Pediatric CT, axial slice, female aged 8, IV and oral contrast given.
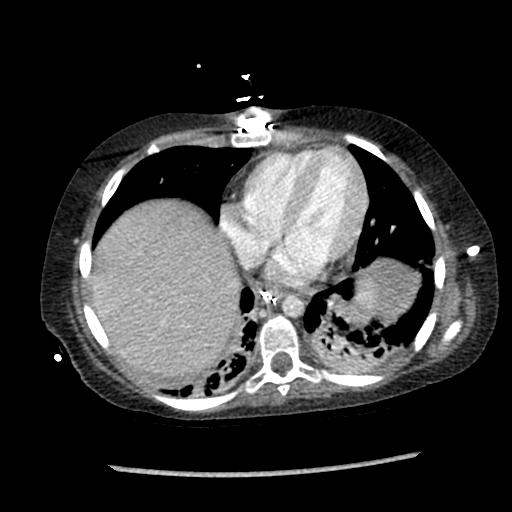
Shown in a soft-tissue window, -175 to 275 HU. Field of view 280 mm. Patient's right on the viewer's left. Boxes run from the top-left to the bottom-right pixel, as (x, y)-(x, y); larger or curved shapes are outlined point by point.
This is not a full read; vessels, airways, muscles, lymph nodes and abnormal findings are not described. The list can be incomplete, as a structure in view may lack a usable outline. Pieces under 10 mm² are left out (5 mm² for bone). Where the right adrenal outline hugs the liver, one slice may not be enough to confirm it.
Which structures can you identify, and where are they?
Liver at outline (160, 199) (181, 202) (196, 210) (210, 224) (227, 249) (239, 281) (235, 325) (224, 347) (204, 369) (179, 376) (150, 375) (131, 366) (110, 340) (92, 290) (94, 253) (103, 236) (129, 209); (354, 278)-(374, 305). Right lung: outline (177, 146) (246, 148) (249, 151) (247, 160) (229, 178) (221, 192) (217, 216) (181, 195) (146, 197) (124, 209) (96, 238) (94, 234) (100, 215) (127, 174) (145, 158). The heart is at outline (324, 142) (344, 145) (365, 180) (367, 210) (351, 261) (329, 282) (302, 291) (254, 281) (240, 266) (220, 224) (220, 205) (227, 185) (253, 157) (269, 148). The esophagus is at (258, 289)-(282, 309). The spinal canal is at (270, 352)-(292, 372). Left lung at (334, 280)-(351, 297); outline (351, 146) (365, 150) (383, 161) (409, 191) (431, 234) (431, 256) (418, 259) (414, 265) (391, 255) (379, 254) (366, 264) (356, 264) (358, 241) (370, 206) (370, 196) (364, 172) (350, 150); (369, 336)-(378, 344); outline (422, 269) (430, 271) (433, 275) (433, 294) (431, 297) (429, 309) (419, 328) (409, 342) (406, 343) (404, 341) (400, 341) (398, 343) (389, 343) (382, 333) (387, 328) (394, 326) (414, 306) (424, 282). Skeleton at (79, 243)-(91, 277); outline (86, 306) (88, 306) (93, 311) (103, 328) (107, 339) (107, 344) (105, 346) (103, 346) (95, 338) (88, 326) (84, 312) (84, 308); (102, 170)-(124, 204); (148, 146)-(156, 153); outline (232, 393) (234, 393) (234, 395) (228, 400) (216, 406) (206, 408) (203, 410) (185, 410) (176, 408) (169, 405) (158, 397) (169, 399) (215, 398) (222, 397); (232, 130)-(271, 146); outline (277, 317) (285, 319) (289, 323) (288, 325) (295, 331) (299, 360) (314, 368) (321, 375) (321, 378) (313, 382) (298, 376) (286, 381) (285, 383) (289, 388) (284, 395) (278, 389) (282, 384) (270, 381) (263, 383) (255, 391) (249, 392) (246, 390) (246, 383) (264, 364) (259, 342) (262, 328) (269, 320) with a hole (281, 350) (286, 351) (290, 355) (293, 363) (293, 367) (284, 377) (281, 377) (270, 369) (271, 357); outline (323, 371) (335, 375) (345, 375) (346, 373) (350, 372) (353, 375) (378, 376) (380, 377) (380, 379) (363, 386) (348, 386) (327, 379) (323, 376); outline (348, 135) (364, 140) (376, 146) (385, 159) (379, 157) (353, 142) (348, 141) (346, 137); (415, 191)-(434, 227); outline (431, 314) (435, 315) (434, 325) (423, 345) (419, 349) (416, 349) (416, 336) (424, 322); (434, 258)-(445, 287); (444, 322)-(460, 340). Outer skin contour: outline (316, 105) (361, 108) (403, 122) (439, 153) (470, 195) (493, 240) (498, 280) (496, 322) (478, 358) (449, 379) (392, 399) (298, 415) (183, 421) (127, 410) (95, 393) (64, 357) (44, 322) (40, 307) (42, 269) (51, 225) (62, 195) (83, 160) (114, 133) (152, 116) (215, 114) (245, 106) (295, 108).